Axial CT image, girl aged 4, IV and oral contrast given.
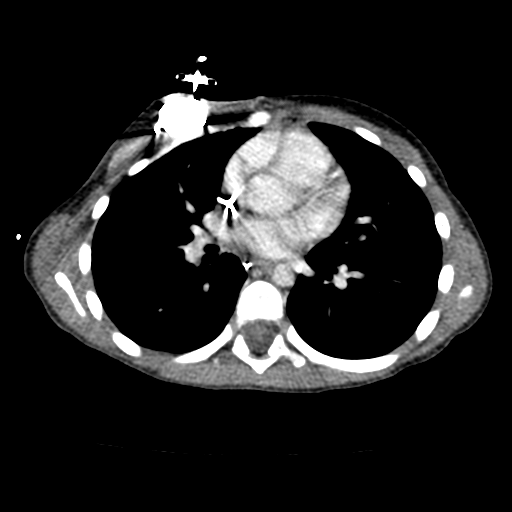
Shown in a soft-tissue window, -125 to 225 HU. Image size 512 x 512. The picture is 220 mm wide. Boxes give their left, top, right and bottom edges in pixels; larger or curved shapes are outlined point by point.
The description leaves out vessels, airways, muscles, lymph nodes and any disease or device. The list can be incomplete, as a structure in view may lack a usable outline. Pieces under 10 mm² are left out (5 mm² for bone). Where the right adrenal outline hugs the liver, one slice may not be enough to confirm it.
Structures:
Right lung: outline (237, 128) (249, 129) (253, 133) (225, 161) (215, 202) (210, 209) (201, 212) (198, 222) (187, 226) (191, 238) (174, 246) (183, 253) (183, 262) (195, 269) (204, 264) (209, 247) (216, 251) (206, 266) (211, 266) (226, 254) (239, 261) (245, 278) (239, 286) (231, 313) (221, 330) (198, 347) (172, 351) (143, 345) (116, 324) (98, 294) (92, 268) (92, 246) (100, 219) (129, 180) (173, 150) (205, 136) with a hole (180, 176) (187, 197) (198, 210) (195, 215) (183, 208) (173, 181)
Heart: outline (270, 129) (299, 129) (313, 135) (333, 157) (348, 186) (345, 206) (335, 227) (305, 249) (281, 259) (260, 256) (231, 240) (219, 219) (223, 182) (230, 159) (249, 139)
Esophagus: left=242, top=258, right=271, bottom=273
Vertebral canal: outline (255, 323) (263, 323) (267, 325) (273, 333) (273, 342) (271, 346) (264, 351) (252, 350) (246, 344) (244, 339) (244, 334) (247, 328)
Left lung: outline (313, 121) (347, 128) (396, 157) (427, 196) (441, 239) (442, 265) (432, 306) (405, 342) (376, 357) (345, 359) (326, 355) (304, 341) (286, 316) (288, 291) (297, 274) (307, 268) (307, 252) (337, 226) (349, 193) (342, 170) (311, 132) (309, 124)
Bone: outline (58, 272) (64, 274) (69, 280) (75, 296) (85, 313) (84, 315) (81, 315) (77, 311) (67, 292) (56, 281) (55, 275); left=78, top=244, right=90, bottom=273; left=86, top=291, right=102, bottom=319; left=92, top=196, right=108, bottom=218; left=113, top=332, right=139, bottom=355; left=129, top=159, right=148, bottom=174; outline (228, 325) (232, 332) (230, 338) (206, 358) (194, 362) (176, 361) (176, 359) (180, 356) (202, 348) (215, 340); outline (239, 335) (243, 338) (248, 349) (248, 355) (253, 359) (267, 359) (270, 356) (268, 353) (270, 346) (273, 343) (276, 336) (280, 335) (286, 348) (292, 354) (295, 354) (303, 358) (304, 362) (302, 365) (296, 366) (289, 355) (282, 354) (261, 373) (258, 373) (248, 363) (233, 352) (232, 348) (234, 346) (235, 339); outline (259, 281) (263, 281) (272, 285) (279, 293) (282, 300) (282, 314) (276, 319) (246, 319) (241, 324) (238, 324) (237, 307) (242, 293) (250, 285); left=250, top=112, right=268, bottom=125; outline (290, 326) (294, 329) (298, 336) (311, 348) (321, 354) (332, 358) (344, 360) (365, 360) (387, 355) (396, 355) (397, 357) (389, 365) (373, 371) (354, 372) (334, 368) (322, 363) (312, 361) (300, 351) (287, 337) (287, 331); left=356, top=127, right=379, bottom=143; left=408, top=166, right=425, bottom=186; left=416, top=311, right=438, bottom=340; left=435, top=212, right=449, bottom=238; left=438, top=265, right=453, bottom=292
Body surface (skin): outline (179, 91) (191, 91) (223, 102) (270, 95) (331, 95) (369, 105) (398, 121) (431, 154) (483, 242) (491, 269) (491, 290) (482, 313) (447, 346) (424, 361) (364, 385) (311, 393) (207, 389) (171, 383) (110, 357) (64, 331) (49, 316) (27, 278) (24, 254) (28, 240) (40, 222) (80, 186) (113, 142) (147, 108)